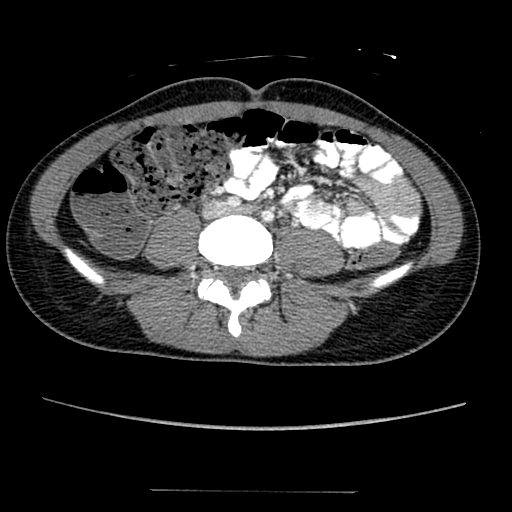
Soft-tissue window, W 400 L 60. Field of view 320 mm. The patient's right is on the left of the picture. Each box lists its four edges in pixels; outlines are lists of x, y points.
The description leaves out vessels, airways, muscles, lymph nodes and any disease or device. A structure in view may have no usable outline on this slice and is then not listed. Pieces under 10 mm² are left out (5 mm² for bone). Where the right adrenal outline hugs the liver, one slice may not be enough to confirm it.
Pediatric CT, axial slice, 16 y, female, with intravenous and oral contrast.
Anatomy:
- Small intestine: outline (249, 108) (262, 108) (296, 120) (346, 128) (383, 148) (399, 162) (418, 194) (420, 219) (417, 230) (401, 244) (377, 239) (346, 252) (330, 234) (304, 226) (279, 205) (283, 194) (294, 184) (312, 184) (337, 204) (351, 199) (367, 199) (347, 178) (313, 162) (308, 150) (289, 154) (277, 149) (283, 166) (272, 183) (255, 199) (245, 199) (230, 192) (224, 186) (234, 172) (230, 154) (245, 136) (243, 115)
- Large intestine: outline (229, 115) (241, 116) (243, 139) (228, 152) (233, 170) (225, 181) (202, 197) (178, 201) (168, 211) (157, 215) (143, 246) (134, 257) (113, 258) (92, 244) (74, 219) (70, 204) (72, 184) (88, 164) (144, 127) (192, 124); outline (375, 243) (389, 243) (396, 245) (401, 249) (401, 252) (397, 257) (391, 261) (381, 265) (362, 269) (347, 268) (347, 262) (353, 253) (361, 248)
- Bones: outline (66, 250) (69, 250) (78, 257) (88, 267) (100, 276) (102, 278) (102, 281) (100, 283) (93, 281) (82, 273) (70, 261); outline (208, 278) (211, 278) (214, 281) (217, 279) (220, 280) (228, 289) (231, 298) (234, 300) (239, 298) (242, 288) (252, 280) (256, 282) (263, 279) (269, 286) (270, 296) (268, 299) (265, 299) (253, 306) (248, 306) (238, 314) (238, 323) (241, 327) (241, 331) (237, 336) (233, 335) (228, 328) (228, 320) (231, 310) (221, 304) (201, 298) (198, 295) (198, 286) (203, 279); outline (228, 215) (247, 216) (264, 227) (272, 243) (272, 251) (268, 258) (248, 266) (222, 265) (210, 261) (200, 252) (198, 248) (200, 234) (212, 222); outline (405, 265) (408, 265) (408, 268) (404, 273) (395, 279) (379, 286) (373, 284) (374, 281) (380, 276)
- Skin surface: outline (199, 76) (222, 76) (252, 86) (286, 78) (309, 78) (339, 86) (402, 125) (445, 160) (473, 202) (479, 226) (480, 254) (475, 284) (467, 303) (437, 338) (399, 359) (369, 365) (191, 361) (87, 347) (60, 335) (28, 308) (12, 281) (6, 256) (10, 210) (28, 174) (54, 147) (78, 130) (155, 89)